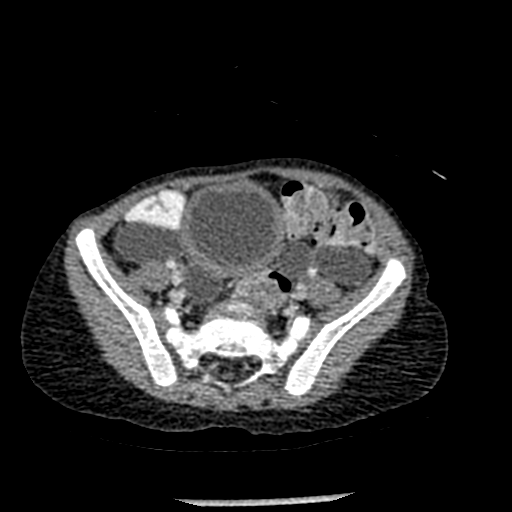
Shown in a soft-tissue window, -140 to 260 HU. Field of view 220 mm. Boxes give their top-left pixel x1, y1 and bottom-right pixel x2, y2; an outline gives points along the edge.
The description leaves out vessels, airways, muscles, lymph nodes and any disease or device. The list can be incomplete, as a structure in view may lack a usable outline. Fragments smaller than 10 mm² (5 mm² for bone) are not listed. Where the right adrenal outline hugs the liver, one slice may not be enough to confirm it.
Axial CT image, boy aged 2, IV and oral contrast given.
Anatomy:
[{"structure": "small intestine", "location": ["x1=122 y1=187 x2=188 y2=230", "outline [287, 179, 303, 181, 319, 190, 331, 192, 340, 197, 340, 200, 320, 219, 315, 220, 311, 224, 310, 230, 304, 236, 294, 241, 289, 240, 286, 234, 284, 208, 279, 194, 281, 183]"]},
{"structure": "urinary bladder", "location": ["outline [234, 180, 254, 182, 275, 198, 282, 211, 283, 237, 279, 251, 269, 265, 241, 275, 226, 276, 206, 268, 192, 255, 182, 237, 182, 227, 194, 192]"]},
{"structure": "large intestine", "location": ["x1=231 y1=267 x2=293 y2=312", "x1=310 y1=199 x2=376 y2=256"]},
{"structure": "skeleton", "location": ["outline [84, 229, 92, 230, 100, 257, 117, 285, 149, 312, 159, 340, 169, 355, 174, 369, 176, 378, 169, 385, 160, 385, 155, 381, 131, 324, 100, 286, 84, 262, 76, 243, 76, 237]", "x1=165 y1=308 x2=179 y2=325", "outline [298, 317, 307, 318, 309, 324, 305, 334, 296, 342, 295, 349, 272, 373, 261, 373, 251, 381, 247, 380, 259, 372, 264, 363, 258, 355, 246, 353, 224, 355, 216, 351, 205, 351, 198, 357, 196, 365, 187, 367, 177, 351, 179, 347, 166, 337, 168, 330, 173, 327, 178, 327, 185, 334, 194, 335, 208, 322, 218, 318, 228, 318, 255, 324, 269, 340, 280, 346, 289, 337, 294, 320]", "outline [391, 259, 397, 260, 402, 265, 405, 277, 380, 304, 354, 323, 334, 343, 313, 377, 314, 380, 310, 387, 299, 395, 290, 393, 285, 386, 290, 371, 297, 360, 326, 324, 346, 314, 369, 294]"]},
{"structure": "outer skin contour", "location": ["outline [284, 157, 322, 162, 352, 175, 394, 209, 417, 242, 425, 262, 429, 288, 443, 316, 448, 338, 443, 371, 426, 394, 403, 407, 344, 427, 304, 434, 260, 435, 229, 428, 190, 432, 148, 429, 75, 411, 52, 399, 37, 385, 22, 354, 22, 319, 42, 264, 73, 220, 135, 184, 159, 174, 187, 167]"]}]